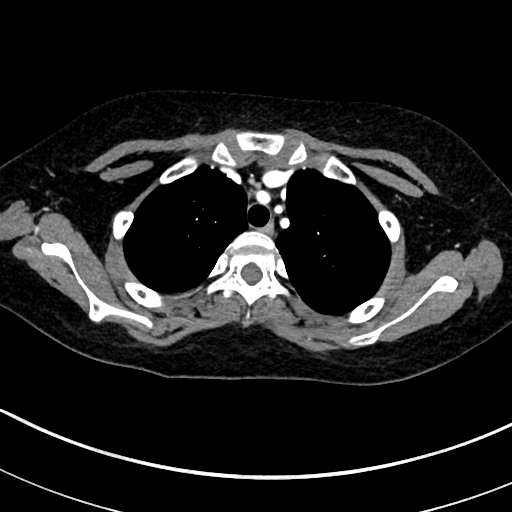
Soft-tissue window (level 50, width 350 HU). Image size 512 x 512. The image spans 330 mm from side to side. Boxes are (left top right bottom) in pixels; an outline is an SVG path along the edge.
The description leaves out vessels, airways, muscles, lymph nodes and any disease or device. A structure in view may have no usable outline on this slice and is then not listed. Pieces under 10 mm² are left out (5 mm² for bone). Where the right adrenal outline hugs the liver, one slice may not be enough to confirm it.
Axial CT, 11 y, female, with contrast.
Outlined structures:
- Vertebral canal: outline M248 264L255 265L259 268L261 273L259 280L255 282H248L243 277L242 270Z
- Right lung: outline M203 166L217 170L243 189L246 217L253 206H262L269 216L262 225L248 221L196 285L181 291L153 289L141 281L128 264L124 252L126 234L141 204L157 188L188 176Z; area 45.5 cm²
- Left lung: outline M307 169L356 188L374 209L389 242V264L377 290L349 311L339 314L317 311L302 299L290 281L276 246L278 235L290 225L286 208L288 182L296 172Z; area 49.5 cm²
- Esophagus: (256 218 273 236)
- Bone: outline M43 243H60L64 245L70 253L71 260L77 275L84 285L99 300L115 308L143 316L151 322V326H148L135 319L117 314H107L99 320L92 319L89 315V298L78 281L74 271L63 258L57 255L45 254L41 249Z; outline M121 212H130L133 215V218L123 235L117 238L114 235V221L116 216Z; outline M127 283H137L152 290L159 297L160 304L158 306L149 307L137 302L126 289Z; outline M186 159L195 160L197 163V166L192 171L183 174L168 182H162L160 180L161 176L167 170Z; outline M249 254L263 256L271 254L275 265L279 259L282 261L286 277L281 275L276 269L273 271V275L286 292L277 293L272 297L269 294H264L251 303H248L236 290H231L227 296L224 294L225 291L223 289L208 291L213 283L229 271L230 261L235 255Z with a hole M250 261L255 262L260 267L263 275L253 286L248 285L239 273L241 268Z; (210 254 227 275); outline M219 144H223L226 148L229 156L235 163L234 165L221 163L216 161L212 157L214 151Z; outline M250 232H256L266 236L272 242L273 247L269 249L262 245L246 244L235 249L231 245L241 235Z; outline M247 133L281 136L283 138V142L278 151L273 154L259 149H242L237 137L238 135Z; (289 145 305 163); outline M332 157L351 172L355 182L352 183L342 181L335 177H329L324 174L326 164L328 160Z; outline M442 276L452 277L457 282V285L452 292L439 290L431 293L408 315L385 327L380 332L377 338L371 343L365 345H354L350 341L352 338L372 332L404 314L414 306L433 284Z; outline M373 298L383 299L382 306L379 310L369 319L364 321H350L352 312L358 306Z; outline M382 211L389 212L394 216L397 221L399 226V235L397 239L394 241H392L389 238L379 221L378 217L380 212Z
- Body surface (skin): outline M150 90H211L311 100L375 102L412 110L443 124L466 142L511 190L510 326L452 361L415 377L377 385H344L298 379L165 377L81 355L2 309L1 164L99 104Z